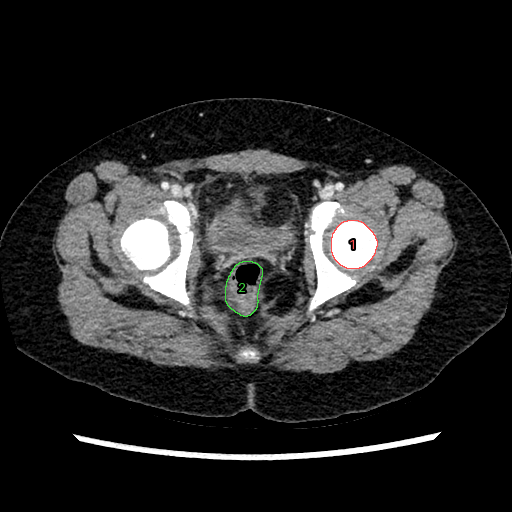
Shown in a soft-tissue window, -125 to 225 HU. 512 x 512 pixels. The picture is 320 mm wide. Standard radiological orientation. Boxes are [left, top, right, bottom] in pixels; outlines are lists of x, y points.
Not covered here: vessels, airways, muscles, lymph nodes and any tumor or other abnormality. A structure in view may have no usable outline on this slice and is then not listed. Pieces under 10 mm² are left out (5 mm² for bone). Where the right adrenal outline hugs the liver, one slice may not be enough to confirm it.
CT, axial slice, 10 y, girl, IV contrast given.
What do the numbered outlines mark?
1: left femoral head
2: rectum
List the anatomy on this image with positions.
Large intestine: [246, 183, 272, 206]
Urinary bladder: [207, 209, 294, 252]
Rectum: [225, 261, 262, 316]
Uterus and cervix: [237, 248, 267, 258]
Right femoral head: [120, 218, 169, 270]
Left femoral head: [331, 220, 377, 268]
Other bones: outline 166,201 177,202 187,209 190,224 188,228 193,234 192,247 185,275 185,292 188,298 186,304 153,289 143,280 145,277 155,276 163,271 180,254 180,233 177,227 168,218 169,214 164,205; outline 325,201 336,202 339,204 339,207 335,210 331,221 323,230 321,236 322,252 340,272 355,280 355,283 348,289 310,309 312,299 318,287 317,271 310,246 310,236 315,233 311,226 311,217 313,210
Skin surface: outline 217,98 269,98 337,112 393,136 458,178 481,201 510,242 510,297 500,319 418,392 364,413 305,423 278,423 247,411 220,418 161,411 67,379 29,357 16,342 1,297 1,229 14,211 49,172 98,140 164,110